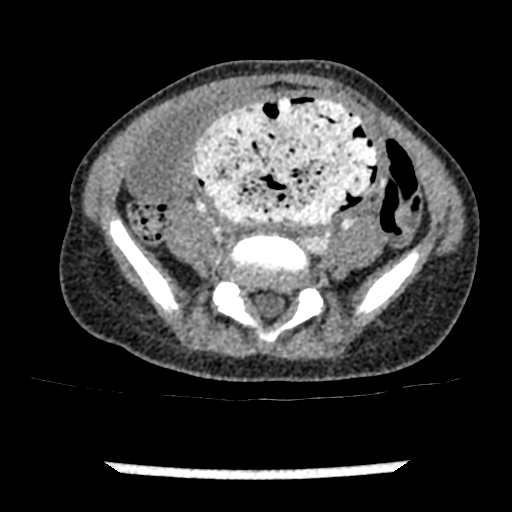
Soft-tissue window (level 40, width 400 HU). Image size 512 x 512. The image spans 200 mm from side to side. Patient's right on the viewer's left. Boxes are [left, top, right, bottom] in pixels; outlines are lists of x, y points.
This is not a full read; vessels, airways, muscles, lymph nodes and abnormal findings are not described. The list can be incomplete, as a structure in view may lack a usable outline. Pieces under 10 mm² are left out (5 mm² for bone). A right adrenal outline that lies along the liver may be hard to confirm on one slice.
Axial CT, 4 y, girl, IV contrast given.
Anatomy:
- Urinary bladder: outline 243,88 258,88 260,92 222,108 199,128 189,144 181,178 171,193 149,200 138,198 131,192 125,173 128,154 136,138 152,121 196,98
- Large intestine: [126, 201, 169, 244]
- Rectum: outline 290,91 338,94 357,102 369,113 377,126 384,151 379,186 359,208 312,231 233,225 208,206 192,181 188,165 192,144 200,130 226,108 249,98
- Small intestine: outline 387,135 396,137 406,148 414,165 422,196 421,216 417,229 410,242 400,248 393,247 384,240 377,224 377,205 386,174 387,154 384,138
- Skeleton: outline 116,220 121,223 136,247 166,281 177,308 169,310 165,309 149,292 142,278 114,241 110,233 110,223; outline 221,282 233,282 238,287 240,291 238,295 243,301 244,310 254,321 256,324 255,325 245,324 218,310 218,306 213,300 213,295 217,286; [231, 235, 306, 271]; outline 306,288 313,288 319,294 322,299 320,311 317,314 312,315 290,328 282,329 271,341 261,338 261,333 268,334 274,332 287,323 294,316 297,311 297,307 300,303 298,299 299,295; outline 413,252 418,255 414,266 392,294 372,310 368,312 364,310 359,311 359,307 375,282
- Outer skin contour: outline 249,59 325,60 361,72 383,88 436,139 465,174 479,219 475,272 465,303 452,328 419,361 390,373 341,381 219,381 150,363 91,334 70,312 60,283 60,253 68,221 72,182 88,150 121,116 172,82 215,64